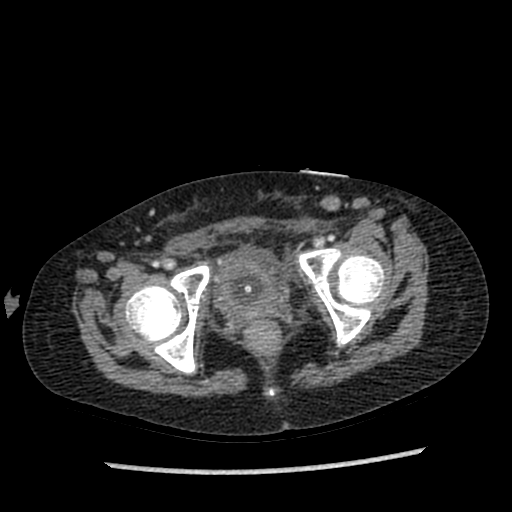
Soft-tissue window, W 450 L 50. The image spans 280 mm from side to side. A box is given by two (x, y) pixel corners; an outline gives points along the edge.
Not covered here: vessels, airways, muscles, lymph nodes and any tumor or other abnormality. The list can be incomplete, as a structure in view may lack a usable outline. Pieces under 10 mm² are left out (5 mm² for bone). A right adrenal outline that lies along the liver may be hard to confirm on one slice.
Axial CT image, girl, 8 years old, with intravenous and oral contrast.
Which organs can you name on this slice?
Head of the right femur, bladder, rectum and head of the left femur.
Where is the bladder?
Outline (243, 262) (253, 262) (265, 272) (270, 282) (273, 296) (268, 302) (262, 305) (246, 309) (232, 309) (224, 298) (220, 284) (220, 275) (228, 266); area 6.1 cm².
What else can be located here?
Head of the right femur: outline (150, 286) (168, 291) (175, 298) (180, 309) (180, 319) (173, 331) (169, 335) (156, 340) (147, 339) (138, 334) (131, 328) (125, 317) (126, 304) (130, 298) (140, 289); area 7.0 cm²
Rectum: outline (264, 317) (273, 318) (277, 322) (281, 333) (281, 343) (279, 348) (273, 355) (269, 357) (262, 357) (253, 353) (247, 347) (241, 335) (242, 329) (251, 320); area 3.8 cm²
Head of the left femur: outline (356, 256) (364, 256) (377, 262) (384, 275) (379, 293) (374, 299) (367, 302) (351, 301) (345, 298) (339, 290) (339, 268) (346, 260); area 5.3 cm²
Remaining bones: outline (202, 265) (208, 268) (209, 277) (196, 304) (198, 307) (192, 343) (195, 367) (190, 372) (183, 372) (157, 353) (155, 348) (169, 341) (174, 336) (179, 335) (187, 327) (190, 320) (185, 294) (182, 291) (179, 292) (170, 284) (172, 279) (181, 272); outline (330, 248) (340, 253) (340, 256) (333, 263) (326, 276) (332, 299) (338, 304) (346, 304) (352, 308) (367, 309) (370, 313) (369, 318) (360, 330) (344, 344) (338, 342) (337, 332) (330, 313) (316, 291) (315, 284) (301, 268) (299, 262) (299, 257) (304, 253)
Body surface (skin): outline (294, 170) (331, 172) (404, 190) (435, 205) (458, 225) (481, 264) (489, 303) (483, 337) (461, 365) (434, 385) (370, 413) (312, 429) (250, 437) (207, 435) (155, 425) (71, 401) (40, 382) (25, 355) (22, 324) (15, 304) (26, 294) (51, 256) (113, 216) (175, 186) (238, 172)